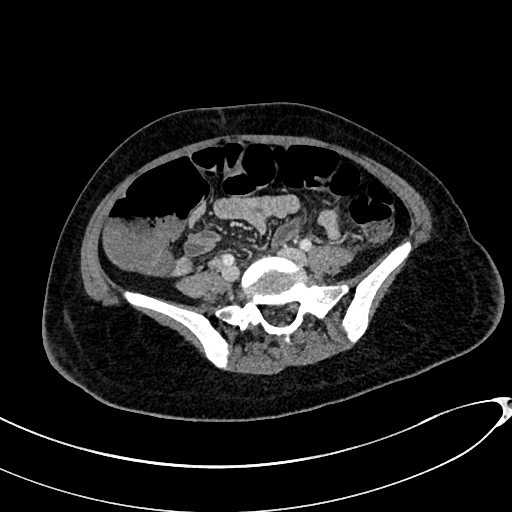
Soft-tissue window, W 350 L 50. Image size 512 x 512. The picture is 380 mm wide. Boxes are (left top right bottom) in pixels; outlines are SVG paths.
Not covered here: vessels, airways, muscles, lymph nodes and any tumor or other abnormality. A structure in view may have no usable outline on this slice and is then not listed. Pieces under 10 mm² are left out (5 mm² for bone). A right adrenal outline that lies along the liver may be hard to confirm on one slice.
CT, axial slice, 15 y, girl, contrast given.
Structures:
- Large intestine: outline M182 154L189 155L192 163L207 178L212 193L192 210L183 231L170 243L175 259L172 272L167 277H157L119 268L106 256L102 246V226L111 205L137 174Z; outline M232 140L273 145L313 144L335 149L359 166L361 185L353 194L337 197L323 190L290 189L276 177L270 185L253 194L227 196L221 188L226 164L222 145Z; (346 179 396 246); about 94.6 cm² on this slice
- Small intestine: outline M196 230H213L221 236V239L216 247L210 252L200 255L191 261L192 270L190 272L182 275L172 276L178 259L185 254L183 246V240L185 236L189 232Z; outline M203 202L206 203L205 211L197 222L191 228H188L187 224L192 212Z; (190 143 224 178); outline M285 193H292L298 196L300 209L296 213L286 217H269L265 224V233L263 234L243 219L218 218L214 214L212 207L214 200L222 197L245 198Z; outline M300 214H302L303 217L299 232L287 241L272 248L270 246V242L277 227L283 222Z; (316 204 341 241); about 31.2 cm² on this slice
- Skeleton: outline M127 292L147 296L203 316L227 345L225 366H218L208 358L202 343L187 326L160 311L130 302L126 297Z; outline M298 282L303 283L308 288L312 286L345 285L347 290L322 317L320 318L307 311L302 314L299 325L286 334L269 333L260 322L253 324L250 321L242 330L237 324L234 325L223 321L216 315L218 310L229 306L243 308L247 303L253 301L256 294L263 296L280 294Z with a hole M292 300H297L300 306L294 321L285 327H274L267 323L255 306L256 303H283Z; outline M267 257L285 258L292 262L297 269L292 272H283L276 269H270L265 271L247 287H244L242 285V277L244 273L252 264Z; outline M406 243H409L410 245L409 251L400 263L385 277L376 290L367 313L366 328L356 340L352 341L348 337V332L343 321L354 298L357 286L395 249Z
- Outer skin contour: outline M267 102L305 104L337 114L387 140L431 172L446 188L499 273L503 287V309L499 321L481 343L458 357L350 399L283 417L256 421H184L125 411L99 401L56 370L46 354L42 339V313L50 267L74 204L106 158L151 122L194 108Z